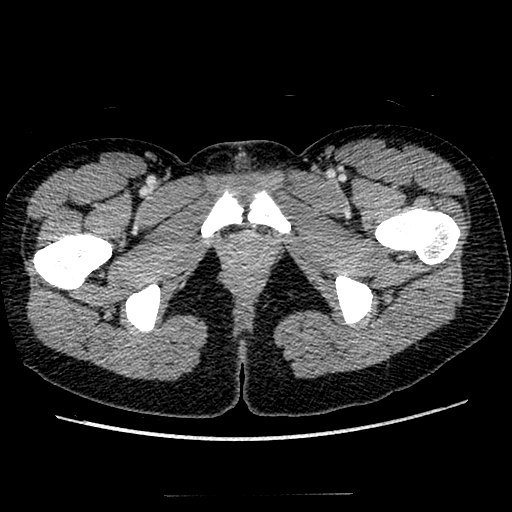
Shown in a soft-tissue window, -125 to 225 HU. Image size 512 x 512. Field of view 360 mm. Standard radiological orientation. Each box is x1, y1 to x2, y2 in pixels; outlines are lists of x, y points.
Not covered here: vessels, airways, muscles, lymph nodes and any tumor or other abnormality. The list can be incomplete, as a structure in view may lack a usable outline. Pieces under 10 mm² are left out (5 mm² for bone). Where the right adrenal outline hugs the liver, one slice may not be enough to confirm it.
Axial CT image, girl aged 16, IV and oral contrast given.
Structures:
Right proximal femur at outline [79, 237, 96, 237, 105, 241, 111, 248, 111, 256, 88, 272, 76, 288, 58, 287, 46, 281, 34, 266, 34, 255, 54, 242]. Rectum: outline [245, 259, 252, 260, 257, 264, 258, 273, 256, 277, 251, 281, 236, 281, 231, 274, 232, 268, 236, 262]. The left proximal femur is at outline [416, 209, 447, 215, 459, 231, 452, 251, 446, 258, 437, 263, 427, 263, 421, 259, 415, 250, 386, 245, 376, 237, 376, 228, 383, 221]. Other bones: outline [152, 284, 156, 285, 159, 288, 159, 305, 153, 327, 147, 331, 142, 331, 138, 329, 127, 318, 126, 301, 133, 294, 145, 289]; outline [226, 193, 230, 194, 241, 207, 241, 221, 239, 223, 229, 223, 224, 225, 217, 229, 211, 235, 204, 236, 202, 234, 202, 225, 218, 200]; outline [261, 192, 264, 192, 268, 195, 287, 220, 290, 226, 288, 231, 282, 233, 267, 224, 255, 223, 249, 220, 248, 215, 251, 210, 250, 205, 256, 198, 256, 196]; outline [342, 274, 352, 280, 364, 284, 371, 293, 371, 305, 369, 311, 358, 321, 353, 323, 348, 323, 344, 319, 336, 292, 336, 279]. The skin surface is at outline [364, 124, 399, 124, 419, 128, 443, 138, 462, 151, 481, 172, 493, 194, 510, 248, 510, 295, 501, 315, 476, 343, 434, 373, 374, 403, 322, 415, 271, 417, 258, 415, 238, 405, 216, 417, 186, 419, 134, 413, 95, 403, 52, 385, 25, 363, 1, 295, 1, 217, 14, 184, 41, 158, 63, 146, 96, 138, 142, 140, 181, 158, 213, 144, 241, 140, 267, 140, 301, 150, 332, 132].